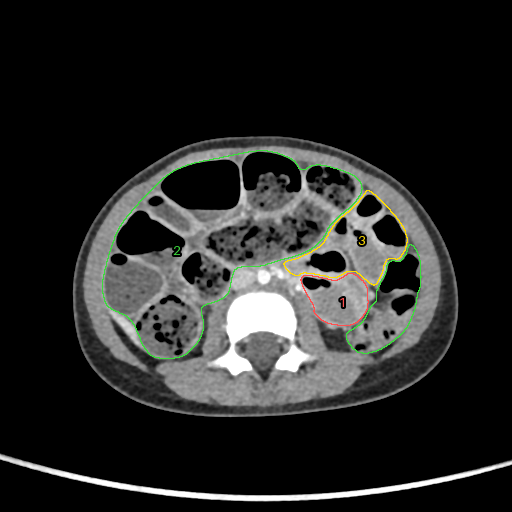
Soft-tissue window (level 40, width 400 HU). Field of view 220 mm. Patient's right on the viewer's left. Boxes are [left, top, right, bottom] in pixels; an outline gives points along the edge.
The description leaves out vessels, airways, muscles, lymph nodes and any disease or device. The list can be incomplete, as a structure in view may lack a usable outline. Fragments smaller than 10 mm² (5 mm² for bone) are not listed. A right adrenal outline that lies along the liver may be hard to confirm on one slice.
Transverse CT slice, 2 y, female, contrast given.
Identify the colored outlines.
1: duodenum
2: large intestine
3: small intestine
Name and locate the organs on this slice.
Liver: outline 110,312 119,314 129,321 137,337 139,343 138,346 129,337 125,330 112,316
Duodenum: outline 347,273 357,275 365,283 367,287 367,309 363,316 353,324 337,325 327,323 314,313 313,305 300,279 303,275 312,275 336,280; 5.0 cm²
Small intestine: outline 366,190 375,194 390,209 407,237 405,250 399,258 386,260 377,283 369,283 355,271 347,271 337,277 290,273 283,263 318,247 334,223; 11.0 cm²
Large intestine: outline 256,150 287,156 301,169 320,164 348,172 360,181 361,193 311,249 265,265 235,269 228,293 201,308 203,330 197,343 186,354 174,358 150,355 132,322 108,307 102,293 106,261 119,226 138,202 173,170 194,162; outline 409,244 414,246 419,256 421,276 411,319 404,331 386,346 368,353 357,352 348,343 346,333 363,320 376,300 376,290 387,263 391,260 399,261 406,253; 62.7 cm²
Bones: outline 251,292 275,293 290,304 296,321 293,342 308,356 295,371 282,370 275,366 279,358 288,351 290,341 285,336 265,330 250,332 233,345 234,351 249,362 250,370 234,375 225,366 214,363 231,346 226,330 230,306 238,297
Skin surface: outline 221,138 294,138 330,146 372,164 413,195 446,246 458,297 457,320 450,344 427,374 405,389 376,401 327,411 259,417 214,417 157,409 122,394 98,375 80,346 72,299 76,261 92,222 111,196 145,168 188,146